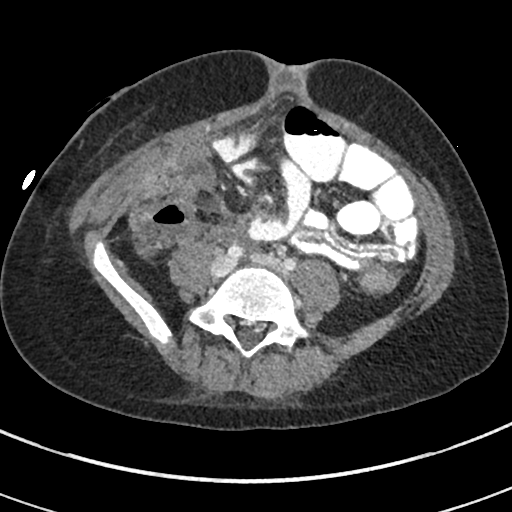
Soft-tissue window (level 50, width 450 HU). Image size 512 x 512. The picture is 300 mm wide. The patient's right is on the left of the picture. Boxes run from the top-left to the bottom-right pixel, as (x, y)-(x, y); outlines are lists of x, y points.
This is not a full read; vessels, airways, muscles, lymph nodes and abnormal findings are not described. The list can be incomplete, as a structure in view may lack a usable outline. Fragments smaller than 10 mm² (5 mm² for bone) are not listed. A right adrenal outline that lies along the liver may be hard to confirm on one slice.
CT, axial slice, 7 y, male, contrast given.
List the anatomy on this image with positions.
Small bowel: outline (295, 103) (309, 106) (343, 133) (382, 156) (404, 179) (415, 204) (419, 232) (418, 247) (405, 276) (386, 266) (347, 269) (321, 255) (304, 254) (283, 241) (224, 244) (208, 240) (168, 247) (158, 231) (132, 230) (129, 227) (128, 209) (158, 162) (186, 143) (235, 130) (256, 128) (260, 131) (263, 138) (253, 151) (270, 168) (251, 188) (239, 181) (223, 160) (214, 155) (210, 159) (224, 206) (231, 213) (244, 215) (259, 195) (282, 193) (285, 186) (278, 158) (285, 145) (281, 126) (286, 111) with a hole (312, 181) (344, 181) (366, 190) (371, 199) (368, 202) (349, 202) (329, 218) (310, 206)
Large bowel: (132, 232)-(164, 259); (356, 268)-(399, 296)
Bone: outline (100, 242) (103, 245) (108, 259) (117, 274) (157, 312) (168, 328) (171, 334) (168, 336) (166, 342) (161, 342) (150, 333) (145, 322) (132, 305) (94, 265) (94, 252) (96, 245); outline (244, 268) (265, 269) (282, 281) (291, 295) (293, 312) (306, 332) (305, 336) (298, 335) (291, 346) (277, 342) (263, 345) (248, 357) (223, 334) (214, 334) (190, 319) (192, 312) (204, 305) (232, 274) with a hole (227, 313) (243, 317) (249, 323) (256, 319) (271, 320) (278, 327) (246, 352) (222, 318)
Body surface (skin): outline (233, 49) (258, 52) (290, 64) (337, 58) (366, 65) (404, 89) (439, 127) (461, 159) (479, 195) (510, 289) (510, 328) (496, 357) (485, 369) (437, 397) (332, 427) (223, 433) (145, 421) (93, 407) (48, 383) (22, 358) (1, 324) (0, 268) (1, 256) (36, 182) (90, 113) (112, 94) (176, 62)